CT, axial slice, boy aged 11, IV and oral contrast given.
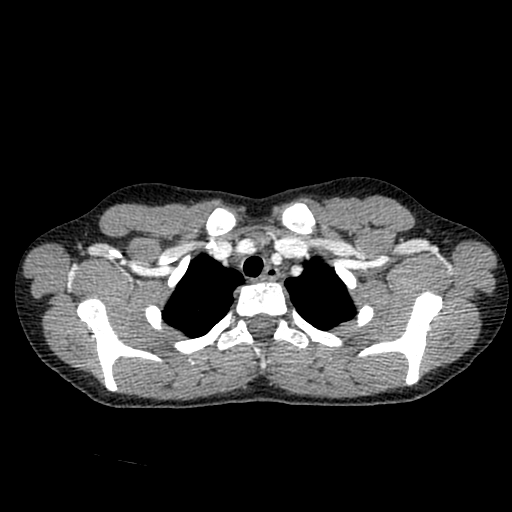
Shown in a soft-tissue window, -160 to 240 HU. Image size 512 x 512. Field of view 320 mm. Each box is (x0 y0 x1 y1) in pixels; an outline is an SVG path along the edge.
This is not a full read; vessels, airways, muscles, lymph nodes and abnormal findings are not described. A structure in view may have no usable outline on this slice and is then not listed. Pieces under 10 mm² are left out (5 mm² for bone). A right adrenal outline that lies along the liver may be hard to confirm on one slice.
Anatomy:
[{"structure": "spinal canal", "location": ["(250 316 276 337)"]},
{"structure": "right lung", "location": ["outline M203 255L224 268L235 270L243 280L231 291V303L225 314L203 334L193 337L171 325L164 318V311L192 262Z"]},
{"structure": "left lung", "location": ["outline M315 259L329 268L341 281L354 312L348 319L326 329L315 326L298 312L286 286V281L289 278L300 276L308 263Z"]},
{"structure": "esophagus", "location": ["(262 265 280 281)"]},
{"structure": "bones", "location": ["outline M89 299L99 300L103 304L109 325L118 340L133 349L152 354L160 360L157 361L139 356L121 355L117 357L112 364V377L116 385V389L114 390L108 388L105 384L102 367L97 354L96 339L93 337L94 333L77 314L78 306Z", "(145 305 160 329)", "outline M188 255L189 262L184 273L174 285L169 286L168 280L172 271Z", "outline M230 313L229 324L219 333L211 343L190 353H184L175 346L177 342L200 338L204 336Z", "(206 208 235 236)", "outline M240 320L244 322L246 329L251 336L252 341L250 343L244 341L236 343L224 349H220L217 344L222 334H225L235 328Z", "(236 283 286 315)", "outline M282 320L287 324V326L290 329L300 332L307 338L308 341L305 347H300L284 339H276L274 337V334Z", "(282 203 314 234)", "outline M293 312H295L304 321L317 330L334 335L341 341V343L337 346H329L322 344L318 341H313L311 337L295 323L292 314Z", "outline M335 265H338L346 269L353 275L356 281L355 287L350 288L344 282L336 272Z", "(358 305 373 326)", "outline M425 292L439 296L442 306L429 323V329L426 332V344L418 369V378L413 383L408 384L406 382L408 361L403 353L389 351L364 356L359 354L374 344L391 342L400 338L406 330L416 299Z"]},
{"structure": "skin surface", "location": ["outline M353 176L387 182L436 214L475 231L495 249L510 279V297L492 340L462 371L423 397L401 403L351 406L252 401L190 408L112 407L90 398L50 368L26 337L14 295L16 272L23 254L38 237L87 212L120 188L157 182L261 197Z"]}]